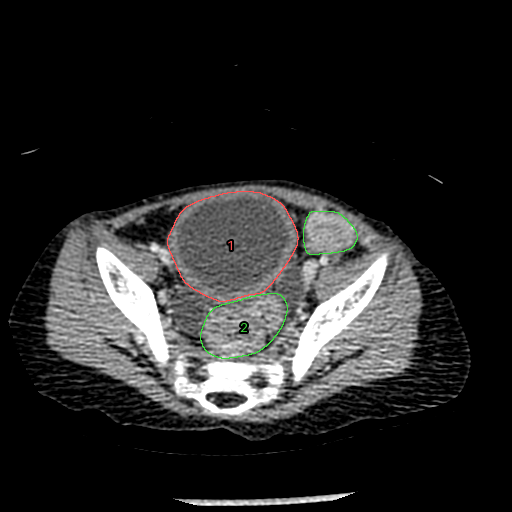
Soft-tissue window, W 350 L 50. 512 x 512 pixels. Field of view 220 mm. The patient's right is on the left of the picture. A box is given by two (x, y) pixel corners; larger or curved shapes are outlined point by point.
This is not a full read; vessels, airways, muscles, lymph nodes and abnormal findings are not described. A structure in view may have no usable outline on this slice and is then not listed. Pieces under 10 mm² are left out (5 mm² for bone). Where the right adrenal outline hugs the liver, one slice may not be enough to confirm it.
Axial CT, boy, 2 years old, with intravenous and oral contrast.
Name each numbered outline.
1: urinary bladder
2: large intestine
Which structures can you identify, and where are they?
Urinary bladder at outline (236, 191) (260, 192) (280, 202) (295, 226) (298, 239) (289, 260) (264, 291) (218, 301) (184, 282) (169, 251) (167, 238) (186, 206) (210, 196); 20.3 cm². Large intestine: outline (267, 293) (280, 294) (286, 302) (287, 311) (281, 328) (266, 346) (255, 353) (229, 358) (214, 356) (204, 349) (200, 333) (206, 316) (214, 307); outline (311, 211) (334, 211) (341, 214) (356, 231) (357, 239) (354, 245) (344, 251) (319, 254) (307, 253) (303, 242) (303, 228) (306, 217); 11.5 cm². Bones at outline (98, 248) (109, 251) (151, 290) (164, 340) (168, 346) (168, 357) (165, 362) (156, 358) (146, 335) (110, 297) (98, 267) (96, 257); outline (177, 362) (184, 364) (181, 375) (186, 379) (186, 382) (194, 384) (198, 388) (210, 378) (208, 368) (205, 367) (211, 363) (232, 362) (253, 365) (256, 369) (243, 381) (255, 391) (254, 393) (258, 399) (263, 396) (262, 391) (268, 385) (270, 379) (266, 369) (260, 366) (275, 365) (277, 363) (281, 366) (283, 375) (275, 397) (267, 401) (260, 401) (240, 413) (216, 413) (204, 407) (194, 397) (188, 397) (186, 395) (189, 392) (188, 390) (184, 392) (176, 390) (175, 382) (179, 375) (175, 369) with a hole (233, 389) (243, 393) (248, 398) (244, 404) (236, 408) (220, 410) (204, 398) (209, 391); outline (383, 255) (385, 255) (386, 261) (385, 269) (371, 299) (345, 328) (318, 350) (306, 371) (296, 380) (291, 358) (296, 354) (295, 350) (298, 347) (300, 336) (316, 308) (351, 285). Skin surface: outline (246, 179) (290, 180) (317, 188) (379, 220) (400, 237) (444, 286) (467, 339) (469, 370) (463, 386) (453, 398) (417, 413) (357, 423) (320, 435) (250, 440) (221, 431) (164, 431) (123, 424) (96, 412) (62, 405) (37, 386) (17, 346) (11, 312) (34, 263) (61, 229) (84, 214) (155, 194) (199, 184).